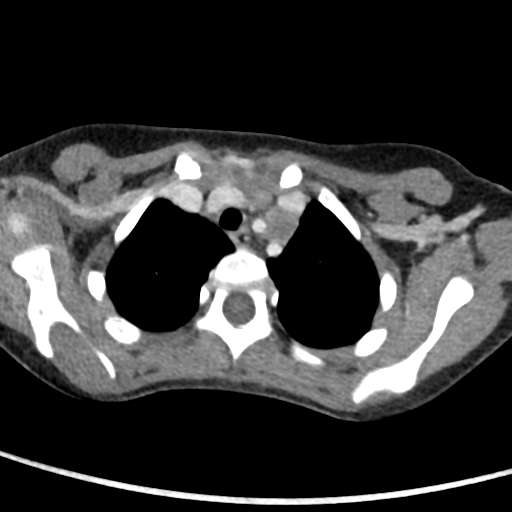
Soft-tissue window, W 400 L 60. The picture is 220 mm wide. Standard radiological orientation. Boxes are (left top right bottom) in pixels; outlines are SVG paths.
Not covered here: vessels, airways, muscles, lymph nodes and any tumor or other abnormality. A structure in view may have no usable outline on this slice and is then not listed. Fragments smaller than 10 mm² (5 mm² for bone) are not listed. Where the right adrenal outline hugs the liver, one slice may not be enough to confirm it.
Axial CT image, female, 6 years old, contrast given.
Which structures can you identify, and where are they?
[{"structure": "right lung", "location": ["outline M158 200L212 224L232 246L208 270L199 287L193 312L182 323L169 329L142 327L124 316L110 295L107 283L108 270L116 254L144 213Z"]},
{"structure": "spinal canal", "location": ["(224 293 253 324)"]},
{"structure": "esophagus", "location": ["(231 226 250 246)"]},
{"structure": "thymus", "location": ["(244 184 272 207)"]},
{"structure": "left lung", "location": ["outline M314 203L330 212L348 232L366 254L377 278V301L367 328L352 341L325 347L304 343L285 327L278 313L280 290L268 268V262L279 258L287 248L306 210Z"]},
{"structure": "skeleton", "location": ["outline M35 246H47L57 298L75 321L79 330L63 321L53 322L48 331V342L52 351L50 357L44 355L36 344L35 333L28 316L30 298L28 283L12 267V262L17 255Z", "(88 271 104 300)", "(97 352 114 377)", "(105 317 139 343)", "outline M148 191L153 197L130 231L123 238L116 241L115 232L121 221L130 211V207Z", "(175 153 201 179)", "outline M239 249H244L262 260L267 274L261 280L252 281L246 285L228 283L227 294L222 303V313L233 327L245 325L255 315V304L249 291L258 289L265 294L270 331L266 336L248 345L234 358L229 346L218 334L198 327L197 323L208 312L220 285L218 281L214 283L215 279L211 273L224 258Z", "(280 164 301 188)", "(294 346 321 364)", "outline M322 188L328 190L355 221L360 233L359 238L356 237L344 223L320 201L319 196Z", "outline M455 277H460L469 283L473 295L451 315L441 335L421 361L413 385L401 392L389 389L377 390L356 402L353 399V393L370 372L406 359L428 338L433 328L439 299L446 286Z", "(355 328 386 356)", "(380 273 396 310)"]},
{"structure": "outer skin contour", "location": ["outline M102 122L252 131L326 142L418 144L439 150L474 172L510 186V342L429 403L402 415L376 421L343 420L284 401L223 391L176 390L114 403L81 401L57 391L1 352L0 348V158L3 152L58 131Z"]}]